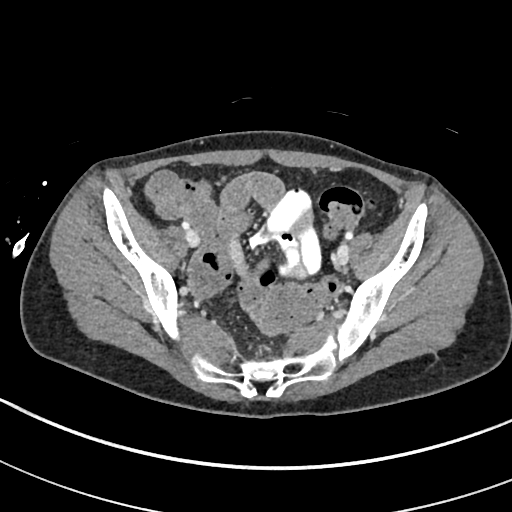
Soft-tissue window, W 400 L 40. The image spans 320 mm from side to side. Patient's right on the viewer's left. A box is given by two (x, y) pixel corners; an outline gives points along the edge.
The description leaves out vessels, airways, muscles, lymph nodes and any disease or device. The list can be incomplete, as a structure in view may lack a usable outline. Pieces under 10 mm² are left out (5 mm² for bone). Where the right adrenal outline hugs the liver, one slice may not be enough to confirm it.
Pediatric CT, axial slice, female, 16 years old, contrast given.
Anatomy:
Large intestine at (143, 168)-(179, 220); (187, 244)-(234, 300); outline (265, 257) (271, 260) (279, 276) (287, 282) (308, 284) (328, 274) (335, 274) (339, 278) (342, 291) (304, 325) (278, 335) (267, 336) (257, 328) (241, 307) (236, 295) (238, 282); outline (333, 184) (347, 184) (353, 186) (361, 192) (365, 200) (373, 197) (378, 203) (361, 216) (352, 231) (344, 229) (334, 239) (330, 240) (323, 234) (324, 214) (316, 206) (316, 199) (325, 187). Small intestine at outline (251, 170) (270, 172) (283, 182) (286, 190) (296, 186) (309, 195) (314, 214) (313, 227) (321, 253) (321, 267) (316, 274) (299, 281) (284, 278) (277, 267) (287, 258) (274, 239) (250, 247) (248, 239) (269, 216) (253, 197) (248, 204) (254, 210) (253, 219) (237, 237) (248, 266) (241, 276) (237, 275) (219, 244) (204, 242) (190, 223) (179, 216) (176, 185) (179, 180) (190, 178) (198, 181) (204, 177) (211, 184) (212, 200) (219, 207) (223, 186). Bones: outline (106, 188) (112, 191) (120, 203) (134, 239) (142, 251) (161, 266) (173, 280) (177, 294) (175, 320) (177, 336) (174, 338) (165, 330) (153, 312) (139, 272) (120, 251) (110, 235) (103, 201); outline (330, 335) (336, 346) (331, 350) (335, 365) (329, 375) (324, 379) (305, 379) (290, 383) (277, 397) (266, 395) (270, 388) (275, 390) (279, 386) (277, 379) (249, 379) (247, 388) (249, 390) (254, 388) (256, 394) (246, 397) (232, 383) (204, 381) (194, 369) (193, 359) (199, 354) (206, 358) (209, 364) (225, 373) (240, 374) (242, 365) (248, 362) (281, 360) (285, 353) (292, 354) (297, 358) (304, 358) (318, 351) with a hole (287, 363) (294, 365) (300, 371) (297, 374) (284, 374) (282, 369) with a hole (235, 375) (242, 375) (244, 382) (242, 384) (235, 382) (232, 379); outline (423, 203) (427, 208) (427, 214) (418, 256) (395, 283) (380, 318) (365, 339) (351, 354) (341, 360) (338, 331) (346, 320) (353, 295) (362, 283) (391, 262) (398, 252) (414, 212). Skin surface at outline (246, 130) (285, 130) (319, 136) (433, 177) (477, 223) (510, 283) (510, 353) (486, 375) (437, 395) (345, 415) (319, 417) (304, 414) (279, 419) (226, 417) (157, 403) (37, 353) (27, 341) (20, 320) (22, 280) (32, 247) (76, 181) (91, 166) (107, 158) (201, 136).